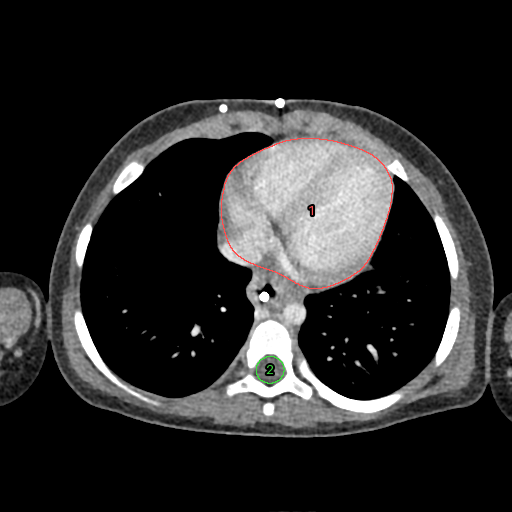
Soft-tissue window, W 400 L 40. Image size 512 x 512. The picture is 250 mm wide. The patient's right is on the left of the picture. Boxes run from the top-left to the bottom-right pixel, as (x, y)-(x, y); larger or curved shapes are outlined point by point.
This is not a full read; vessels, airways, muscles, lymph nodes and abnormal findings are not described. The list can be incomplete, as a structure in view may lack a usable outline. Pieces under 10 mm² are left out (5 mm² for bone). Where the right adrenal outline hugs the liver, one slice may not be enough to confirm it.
Axial CT image, 3 y, male, contrast given.
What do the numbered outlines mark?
1: heart
2: spinal canal
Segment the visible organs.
[{"structure": "spinal canal", "location": ["(256, 356)-(284, 383)"]},
{"structure": "right lung", "location": ["outline (252, 132) (266, 136) (269, 142) (237, 160) (224, 175) (217, 198) (214, 228) (217, 251) (228, 262) (250, 272) (244, 288) (245, 297) (253, 308) (247, 335) (228, 365) (202, 389) (177, 397) (143, 389) (120, 376) (103, 359) (84, 317) (82, 272) (92, 233) (109, 204) (136, 181) (153, 160) (175, 144) (192, 138) (222, 140) with a hole (194, 323) (202, 326) (203, 338) (189, 335)"], "area": "75.8 cm²"},
{"structure": "left lung", "location": ["outline (396, 178) (403, 181) (419, 199) (439, 236) (449, 272) (447, 319) (433, 356) (414, 377) (385, 395) (355, 399) (324, 383) (304, 355) (298, 343) (298, 335) (307, 316) (304, 300) (310, 294) (336, 288) (373, 269) (372, 261) (392, 209)"], "area": "45.9 cm²"},
{"structure": "heart", "location": ["outline (297, 138) (333, 140) (362, 149) (384, 165) (392, 183) (387, 218) (369, 259) (350, 277) (322, 288) (299, 285) (238, 256) (227, 241) (221, 219) (224, 183) (233, 167) (264, 148)"], "area": "48.0 cm²"},
{"structure": "esophagus", "location": ["(248, 274)-(297, 309)"], "area": "3.3 cm²"},
{"structure": "bones", "location": ["outline (76, 314) (80, 314) (82, 317) (91, 341) (103, 364) (110, 374) (120, 383) (127, 386) (137, 394) (154, 400) (156, 404) (149, 403) (120, 387) (96, 366) (84, 349) (78, 336) (75, 324)", "(76, 226)-(91, 263)", "outline (132, 163) (136, 163) (141, 166) (141, 172) (130, 183) (122, 189) (116, 191) (114, 189) (114, 185) (118, 177) (124, 169)", "outline (269, 320) (277, 322) (287, 331) (291, 341) (291, 367) (294, 375) (311, 389) (309, 397) (304, 398) (291, 391) (284, 391) (272, 396) (264, 396) (252, 391) (241, 391) (232, 394) (228, 392) (230, 386) (247, 376) (253, 377) (268, 387) (275, 385) (285, 377) (286, 368) (283, 362) (273, 353) (264, 354) (253, 366) (248, 364) (247, 352) (252, 335) (260, 324)", "(264, 404)-(273, 414)", "outline (303, 363) (306, 365) (308, 370) (317, 380) (337, 394) (346, 398) (352, 400) (376, 400) (395, 394) (398, 397) (390, 405) (372, 412) (352, 411) (339, 407) (323, 397) (312, 383) (303, 375) (300, 369) (300, 366)", "(389, 161)-(405, 178)", "outline (437, 218) (439, 218) (445, 225) (455, 248) (457, 257) (457, 273) (455, 275) (453, 275) (450, 271) (444, 246) (436, 225)", "outline (454, 309) (456, 309) (459, 312) (457, 334) (451, 349) (445, 358) (438, 363) (436, 361) (436, 355) (446, 328) (448, 318) (450, 313)"]},
{"structure": "skin surface", "location": ["outline (212, 98) (273, 98) (279, 107) (286, 98) (329, 100) (359, 106) (402, 126) (443, 163) (475, 215) (487, 246) (497, 288) (511, 297) (510, 417) (494, 403) (483, 399) (457, 409) (349, 435) (256, 437) (204, 433) (147, 423) (93, 405) (83, 399) (53, 367) (44, 368) (18, 397) (1, 403) (1, 273) (13, 272) (38, 280) (44, 277) (52, 264) (66, 219) (82, 187) (106, 153) (145, 118) (175, 104)"]}]